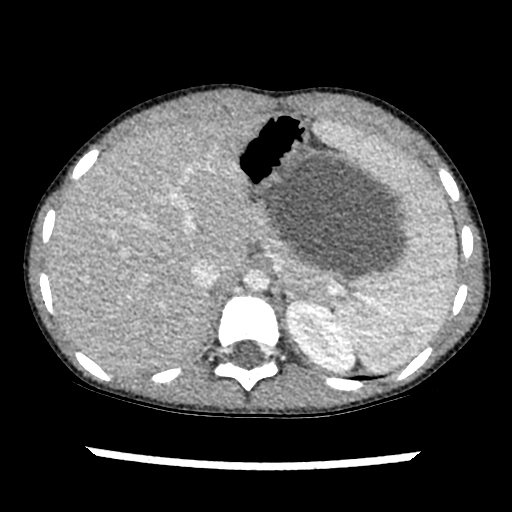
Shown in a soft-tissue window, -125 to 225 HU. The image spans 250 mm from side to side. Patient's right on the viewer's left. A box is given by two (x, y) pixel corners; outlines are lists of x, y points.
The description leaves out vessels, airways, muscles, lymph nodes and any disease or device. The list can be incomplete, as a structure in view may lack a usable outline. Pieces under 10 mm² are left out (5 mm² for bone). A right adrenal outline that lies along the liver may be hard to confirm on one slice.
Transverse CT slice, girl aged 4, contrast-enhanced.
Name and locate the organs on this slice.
Vertebral canal at (228, 339)-(265, 368). The liver is at outline (254, 113) (267, 114) (240, 141) (232, 159) (241, 183) (251, 247) (245, 263) (223, 273) (213, 286) (205, 344) (188, 360) (170, 369) (133, 378) (108, 372) (72, 343) (54, 305) (49, 254) (62, 205) (85, 173) (116, 142) (133, 132) (181, 118). Spleen at outline (322, 118) (364, 128) (414, 157) (441, 188) (453, 220) (457, 274) (449, 309) (433, 337) (416, 355) (397, 369) (382, 374) (372, 374) (365, 368) (334, 314) (335, 300) (347, 294) (345, 286) (324, 278) (282, 238) (263, 212) (268, 186) (285, 165) (310, 150) (332, 149) (312, 131) (312, 122). Stomach at outline (278, 111) (293, 112) (303, 118) (309, 126) (309, 140) (302, 151) (287, 160) (270, 177) (263, 193) (260, 213) (251, 216) (241, 174) (236, 164) (236, 153) (249, 134) (267, 116). The pancreas is at outline (255, 217) (265, 219) (284, 244) (318, 275) (333, 298) (331, 305) (324, 305) (313, 301) (299, 294) (282, 281) (269, 252) (263, 243) (252, 233) (250, 221). Left adrenal: (281, 283)-(301, 302). Left kidney at outline (301, 300) (318, 304) (332, 315) (355, 353) (355, 362) (349, 370) (333, 372) (323, 369) (309, 359) (297, 345) (286, 324) (285, 313) (289, 304). Bone: (39, 274)-(52, 312); (42, 210)-(55, 242); (72, 150)-(98, 179); (76, 352)-(109, 380); (152, 368)-(180, 382); outline (271, 362) (275, 365) (277, 371) (271, 376) (262, 377) (258, 379) (248, 390) (234, 377) (218, 375) (215, 372) (216, 368) (221, 364) (230, 363) (234, 366) (250, 370) (256, 367) (261, 367); (218, 296)-(278, 346); (326, 377)-(361, 390); outline (428, 347) (431, 348) (431, 352) (427, 359) (412, 373) (402, 379) (398, 379) (398, 376) (409, 363) (418, 354); (439, 169)-(458, 200); (452, 285)-(467, 314); (461, 226)-(473, 257). Body surface (skin): outline (216, 83) (270, 90) (339, 87) (364, 92) (410, 116) (447, 153) (467, 185) (481, 218) (489, 253) (490, 292) (485, 313) (475, 332) (424, 381) (393, 397) (332, 415) (215, 417) (169, 412) (105, 395) (78, 378) (54, 352) (36, 322) (24, 283) (26, 237) (41, 197) (74, 153) (121, 113) (168, 92).